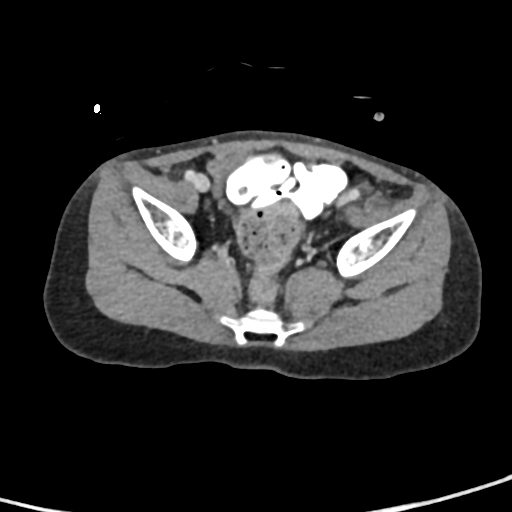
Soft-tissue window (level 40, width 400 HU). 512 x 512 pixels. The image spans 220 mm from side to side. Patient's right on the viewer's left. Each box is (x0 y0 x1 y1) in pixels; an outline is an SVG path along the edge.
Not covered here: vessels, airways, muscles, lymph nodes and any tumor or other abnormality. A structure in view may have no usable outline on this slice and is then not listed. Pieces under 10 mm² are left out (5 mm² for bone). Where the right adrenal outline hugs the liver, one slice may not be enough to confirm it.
Pediatric CT, axial slice, girl aged 4, contrast given.
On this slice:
Large bowel: outline M275 151L287 161L306 160L335 166L347 180L336 198L306 223L288 261L282 258L253 259L243 253L236 234L238 210L226 196L227 178L233 170L252 155Z; area 16.2 cm²
Bladder: outline M242 152H248L247 156L239 165L231 169L227 173L225 177L224 193L222 196L215 198L212 195L213 179L206 167V162L208 160H219Z; area 1.6 cm²
Rectum: outline M264 260H281L284 262V265L277 273L279 289L273 305L268 311L257 310L248 294V287L254 272L255 263Z; area 2.5 cm²
Bone: outline M135 187H138L174 209L188 223L195 239V249L188 260H180L172 256L151 234L134 198L133 189Z; outline M256 310H264L275 314L277 319L281 323L280 327L284 332L293 330L296 327L295 324L298 323H301L303 325V328L286 336L281 345H277L275 343L278 335L274 332H257L250 330H246L243 332L242 334L245 342L239 343L236 339V334L234 330L229 325L223 323L221 319L223 317H226L239 322L243 318L248 317L251 312Z; outline M410 209L415 212L412 220L400 238L385 255L357 274L343 276L340 273L337 257L344 244L350 238L373 225L393 218Z
Body surface (skin): outline M236 130L295 132L331 140L396 162L432 180L463 215L479 255L481 315L471 343L448 361L381 379H302L218 363L128 367L94 361L71 351L50 326L44 307V286L56 232L74 193L101 164L123 152Z